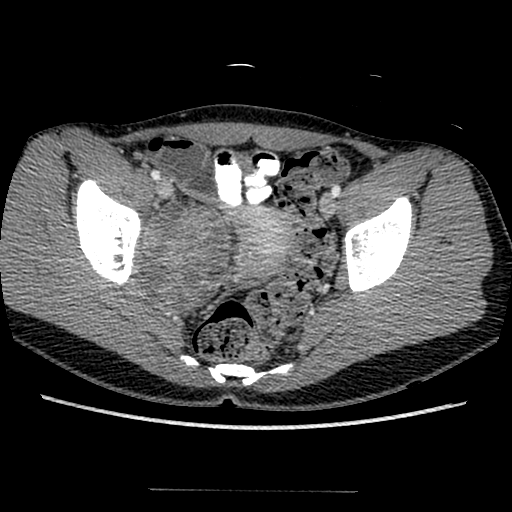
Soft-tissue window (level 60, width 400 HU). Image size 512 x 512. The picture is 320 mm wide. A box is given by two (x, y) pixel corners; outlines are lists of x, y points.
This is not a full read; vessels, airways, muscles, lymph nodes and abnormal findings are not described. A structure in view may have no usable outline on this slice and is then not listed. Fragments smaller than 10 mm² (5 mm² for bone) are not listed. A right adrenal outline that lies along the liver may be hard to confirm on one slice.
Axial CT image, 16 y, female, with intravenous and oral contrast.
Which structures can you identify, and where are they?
Small intestine at outline (218, 148) (230, 148) (236, 151) (267, 150) (274, 153) (279, 161) (279, 170) (276, 175) (269, 175) (266, 179) (272, 190) (271, 194) (257, 204) (244, 203) (231, 206) (224, 203) (219, 197) (218, 173) (213, 160) (214, 152). Large intestine at outline (161, 134) (171, 134) (195, 140) (207, 148) (216, 174) (217, 194) (213, 199) (203, 201) (190, 196) (148, 159) (144, 152) (147, 141) (153, 136); outline (309, 149) (334, 150) (343, 154) (348, 159) (350, 174) (341, 183) (323, 186) (317, 192) (317, 209) (327, 229) (327, 242) (321, 255) (322, 273) (310, 286) (308, 310) (297, 324) (297, 333) (289, 341) (276, 343) (262, 326) (246, 296) (277, 275) (288, 258) (291, 227) (275, 203) (274, 190) (286, 158). The rectum is at outline (227, 299) (244, 302) (262, 327) (270, 345) (270, 353) (265, 361) (261, 363) (208, 362) (198, 357) (192, 350) (190, 339) (194, 329) (219, 303). Uterus and cervix at outline (243, 206) (267, 207) (277, 212) (286, 223) (288, 246) (285, 257) (280, 266) (267, 275) (241, 278) (237, 274) (241, 248) (231, 215) (234, 210). Bones: outline (88, 179) (93, 180) (108, 197) (136, 212) (140, 221) (131, 272) (121, 284) (99, 274) (79, 246) (75, 217) (77, 194) (79, 187); (181, 356)-(197, 365); outline (218, 364) (241, 364) (252, 368) (256, 373) (266, 373) (250, 384) (244, 384) (242, 381) (245, 377) (244, 376) (229, 375) (222, 373) (221, 375) (225, 380) (223, 382) (218, 382) (212, 376) (209, 369) (214, 368); (269, 364)-(291, 373); outline (399, 197) (405, 197) (411, 207) (410, 236) (400, 264) (383, 282) (355, 292) (350, 287) (348, 279) (346, 233) (359, 223) (385, 211). Skin surface at outline (212, 104) (247, 104) (305, 112) (375, 136) (436, 144) (470, 162) (487, 182) (510, 230) (510, 297) (494, 341) (457, 365) (394, 393) (344, 407) (305, 412) (260, 411) (234, 405) (184, 407) (144, 401) (83, 379) (20, 343) (12, 331) (1, 298) (0, 230) (1, 213) (16, 166) (32, 136) (60, 124) (125, 124).